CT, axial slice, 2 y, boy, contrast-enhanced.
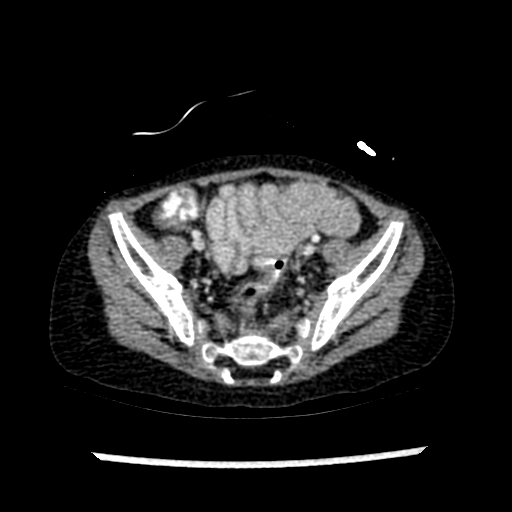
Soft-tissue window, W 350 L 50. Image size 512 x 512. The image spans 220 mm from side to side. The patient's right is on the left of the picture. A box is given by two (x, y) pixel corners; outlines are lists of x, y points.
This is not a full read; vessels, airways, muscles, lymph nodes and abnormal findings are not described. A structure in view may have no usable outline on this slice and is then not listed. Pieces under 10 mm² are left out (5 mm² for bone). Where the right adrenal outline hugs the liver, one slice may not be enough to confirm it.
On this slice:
| Organ or tissue | Where |
|---|---|
| Small intestine | (152, 184)-(199, 232); outline (254, 178) (259, 186) (270, 181) (280, 189) (299, 179) (343, 189) (352, 196) (361, 215) (359, 228) (349, 237) (329, 236) (316, 230) (289, 254) (270, 256) (254, 251) (249, 257) (246, 273) (228, 279) (219, 272) (210, 256) (211, 243) (205, 230) (206, 212) (220, 186) (231, 182) (236, 186); 21.8 cm² |
| Rectum | (230, 280)-(261, 318); 1.6 cm² |
| Large intestine | outline (254, 253) (260, 253) (271, 258) (283, 256) (289, 257) (287, 266) (273, 288) (273, 290) (263, 297) (261, 296) (262, 288) (255, 281) (259, 273) (252, 267) (250, 263) (251, 257); 1.9 cm² |
| Bones | outline (115, 213) (121, 213) (123, 220) (141, 247) (180, 284) (180, 295) (190, 313) (192, 322) (193, 340) (190, 345) (180, 339) (168, 317) (124, 259) (109, 217); (202, 336)-(302, 364); (223, 372)-(232, 382); (272, 372)-(279, 381); outline (391, 222) (400, 222) (402, 226) (397, 244) (386, 266) (340, 320) (329, 338) (319, 347) (312, 349) (316, 325) (328, 299) (328, 287) (337, 278) (349, 273) (375, 247) |
| Skin surface | outline (260, 153) (296, 154) (330, 163) (404, 202) (423, 217) (447, 259) (454, 286) (453, 322) (438, 355) (421, 369) (374, 389) (275, 410) (196, 407) (111, 389) (67, 371) (56, 359) (50, 344) (51, 292) (66, 246) (96, 206) (118, 191) (197, 162) (228, 155) |